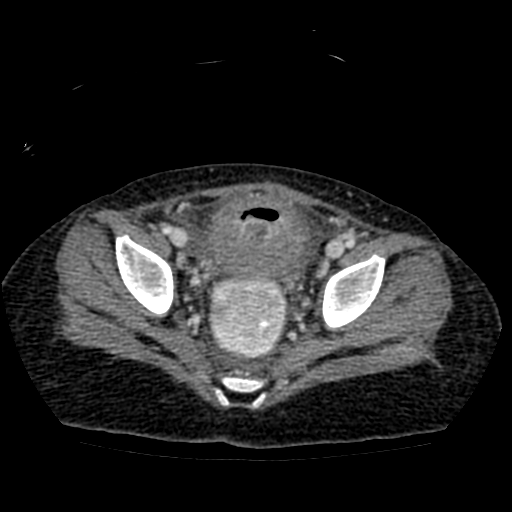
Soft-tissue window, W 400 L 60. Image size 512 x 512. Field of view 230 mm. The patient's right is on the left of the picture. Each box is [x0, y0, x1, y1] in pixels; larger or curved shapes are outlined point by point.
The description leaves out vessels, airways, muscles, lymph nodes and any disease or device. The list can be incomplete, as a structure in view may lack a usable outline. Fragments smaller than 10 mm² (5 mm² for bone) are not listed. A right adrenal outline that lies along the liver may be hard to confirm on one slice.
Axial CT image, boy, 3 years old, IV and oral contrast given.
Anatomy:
| Organ or tissue | Where |
|---|---|
| Rectum | outline 227,278 266,280 281,287 287,296 288,313 283,335 279,343 262,357 248,359 230,355 221,350 212,339 207,321 207,303 213,286 |
| Urinary bladder | outline 244,193 274,194 299,208 307,233 307,252 291,273 275,278 247,277 230,273 218,263 211,233 214,214 228,199 |
| Bones | outline 124,235 156,254 170,268 173,296 169,307 161,314 157,314 143,305 122,279 116,257 116,239; [214, 388, 228, 408]; [223, 378, 261, 390]; [252, 392, 266, 406]; outline 374,254 384,259 383,275 375,297 365,310 351,321 337,327 329,326 322,311 324,291 328,281 343,269 368,260 |
| Skin surface | outline 226,162 288,166 357,186 422,220 492,281 500,299 498,334 475,386 446,424 429,433 398,439 258,450 172,443 91,431 72,426 55,413 34,382 19,351 1,301 1,277 37,236 79,206 150,174 |